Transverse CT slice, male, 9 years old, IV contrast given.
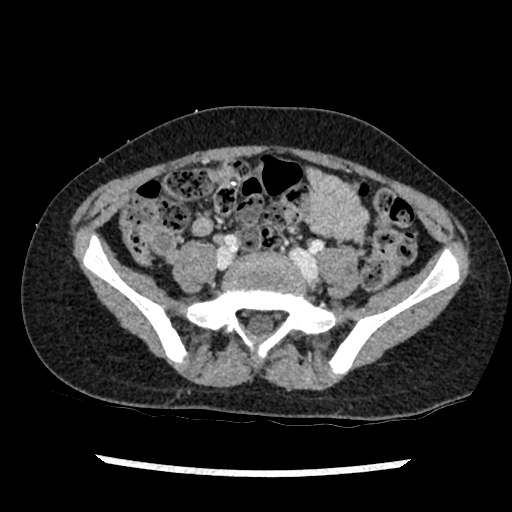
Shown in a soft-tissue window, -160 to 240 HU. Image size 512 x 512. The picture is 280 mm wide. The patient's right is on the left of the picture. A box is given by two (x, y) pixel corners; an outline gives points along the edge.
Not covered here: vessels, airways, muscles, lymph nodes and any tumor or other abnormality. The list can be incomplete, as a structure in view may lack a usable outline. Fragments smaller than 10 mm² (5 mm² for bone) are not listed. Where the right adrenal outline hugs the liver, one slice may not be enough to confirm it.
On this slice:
Small intestine at outline (230, 156) (245, 157) (251, 165) (237, 186) (241, 198) (255, 195) (267, 199) (281, 197) (306, 179) (304, 168) (307, 164) (349, 183) (370, 214) (371, 222) (363, 242) (353, 245) (324, 238) (301, 222) (283, 229) (281, 242) (275, 249) (242, 251) (235, 221) (215, 213) (212, 230) (205, 235) (187, 237) (180, 244) (173, 262) (152, 259) (146, 267) (138, 264) (129, 253) (119, 228) (120, 210) (129, 196) (144, 182) (171, 169) (213, 167). Large intestine: (239, 153)-(302, 197); outline (359, 180) (387, 186) (399, 193) (413, 208) (419, 227) (414, 261) (404, 266) (394, 280) (375, 291) (363, 288) (360, 283) (361, 269) (370, 252) (369, 243) (375, 219) (371, 206) (354, 187) (354, 183). Bones at outline (93, 237) (98, 240) (109, 264) (120, 279) (136, 293) (157, 304) (163, 310) (185, 351) (180, 361) (175, 361) (166, 354) (157, 332) (142, 311) (126, 295) (84, 264) (84, 256); outline (252, 290) (299, 296) (312, 306) (331, 313) (334, 323) (326, 330) (316, 333) (291, 329) (264, 355) (261, 355) (260, 346) (283, 325) (289, 315) (287, 311) (247, 307) (238, 309) (235, 312) (237, 323) (249, 343) (237, 331) (226, 325) (213, 329) (195, 323) (188, 316) (188, 309) (194, 304) (212, 301) (229, 291); outline (446, 250) (451, 253) (457, 263) (457, 280) (386, 320) (364, 342) (351, 365) (342, 373) (334, 372) (330, 361) (357, 323) (368, 316) (385, 312) (408, 298) (430, 274). Skin surface at outline (230, 105) (321, 108) (359, 118) (397, 141) (457, 190) (483, 216) (510, 264) (510, 298) (487, 363) (463, 399) (435, 411) (379, 423) (285, 419) (200, 410) (136, 409) (84, 395) (63, 383) (42, 362) (24, 325) (21, 286) (28, 246) (47, 206) (79, 173) (140, 134) (191, 112).